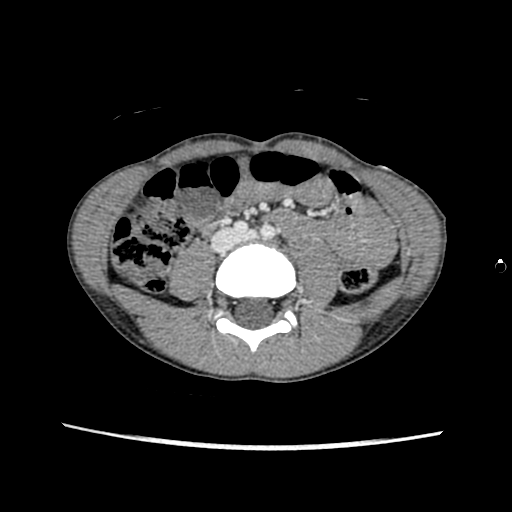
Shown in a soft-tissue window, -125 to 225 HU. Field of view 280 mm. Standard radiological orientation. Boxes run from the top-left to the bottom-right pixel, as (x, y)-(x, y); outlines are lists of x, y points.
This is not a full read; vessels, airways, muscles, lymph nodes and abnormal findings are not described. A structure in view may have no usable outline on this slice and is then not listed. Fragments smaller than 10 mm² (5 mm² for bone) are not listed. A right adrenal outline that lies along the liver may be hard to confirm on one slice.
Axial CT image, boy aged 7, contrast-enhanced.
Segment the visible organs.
[{"structure": "small intestine", "location": ["outline (229, 153) (245, 154) (245, 176) (252, 182) (269, 186) (290, 189) (302, 186) (315, 179) (328, 165) (351, 172) (391, 218) (398, 237) (395, 256) (382, 267) (354, 261) (339, 256) (324, 239) (292, 243) (271, 222) (260, 220) (263, 214) (278, 207) (320, 216) (323, 212) (320, 204) (305, 206) (286, 198) (259, 201) (196, 230) (185, 211) (149, 200) (141, 192) (143, 183) (161, 168) (190, 162) (207, 173) (212, 169) (212, 156)"]},
{"structure": "large intestine", "location": ["outline (134, 197) (179, 210) (187, 217) (191, 227) (191, 237) (174, 256) (166, 287) (158, 293) (136, 287) (122, 277) (111, 262) (112, 227)", "(194, 159)-(209, 171)", "(246, 150)-(321, 186)", "(338, 264)-(378, 294)"]},
{"structure": "bones", "location": ["outline (256, 243) (273, 248) (286, 258) (294, 270) (295, 285) (289, 291) (276, 297) (234, 297) (219, 289) (216, 285) (216, 275) (223, 261) (235, 250)", "outline (288, 311) (290, 311) (293, 314) (296, 323) (292, 325) (289, 331) (287, 332) (277, 332) (264, 338) (254, 350) (252, 350) (250, 346) (240, 337) (230, 333) (222, 333) (216, 326) (216, 322) (220, 318) (226, 318) (232, 323) (247, 330) (258, 330) (277, 323) (280, 320) (285, 320) (288, 323) (289, 320) (284, 315)"]},
{"structure": "skin surface", "location": ["outline (291, 132) (320, 136) (363, 160) (389, 168) (416, 184) (436, 203) (445, 220) (445, 256) (439, 277) (421, 307) (397, 333) (373, 352) (335, 371) (296, 382) (227, 381) (203, 377) (168, 365) (130, 343) (96, 308) (70, 264) (68, 225) (83, 195) (114, 170) (153, 156) (193, 136) (227, 133) (252, 140) (267, 140)"]}]